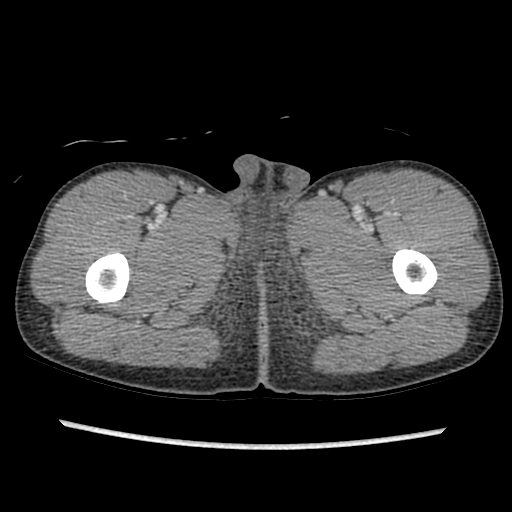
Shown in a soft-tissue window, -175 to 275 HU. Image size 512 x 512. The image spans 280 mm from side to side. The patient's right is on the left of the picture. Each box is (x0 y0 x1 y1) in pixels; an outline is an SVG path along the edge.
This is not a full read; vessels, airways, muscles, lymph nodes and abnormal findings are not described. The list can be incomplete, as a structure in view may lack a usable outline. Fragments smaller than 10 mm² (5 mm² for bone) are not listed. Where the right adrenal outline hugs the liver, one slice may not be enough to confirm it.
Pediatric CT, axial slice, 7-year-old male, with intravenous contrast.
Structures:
[{"structure": "gonads (testes)", "location": ["outline M244 157H254L258 161V172L254 178H246L242 176L237 168L238 162Z", "outline M288 168H294L303 172L305 176L303 182L295 186L286 184L283 180V175L285 170Z"]},
{"structure": "skeleton", "location": ["outline M116 252L122 254L128 263V283L126 290L120 299L102 303L93 298L87 291L85 285L86 272L99 258L109 253Z", "outline M400 249H412L418 251L424 254L433 264L436 270L437 278L435 283L425 293L409 294L405 292L396 281L392 270V261L395 253Z"]},
{"structure": "outer skin contour", "location": ["outline M245 156L291 164L314 175L377 162L414 160L453 176L477 202L499 265L502 317L488 350L470 366L430 381L380 393L330 396L286 394L262 389L213 395L159 393L79 373L30 349L16 320L18 273L45 207L65 183L94 166L129 161L172 166L215 186L226 187L234 181L236 165Z"]}]